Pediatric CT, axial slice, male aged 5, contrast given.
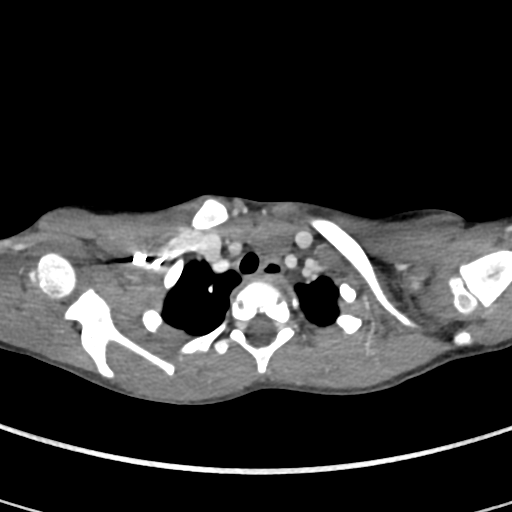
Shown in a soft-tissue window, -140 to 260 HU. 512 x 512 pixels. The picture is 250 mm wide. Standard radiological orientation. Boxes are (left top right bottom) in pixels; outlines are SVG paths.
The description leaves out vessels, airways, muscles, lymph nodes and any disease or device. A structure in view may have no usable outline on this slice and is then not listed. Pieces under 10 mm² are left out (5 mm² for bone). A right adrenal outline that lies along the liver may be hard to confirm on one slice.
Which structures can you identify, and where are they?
Spinal canal: outline M262 314L268 316L275 322L276 329L274 335L267 342L255 343L247 337L246 327L248 322L253 317Z
Right lung: outline M193 262L205 263L216 276L232 271L239 277L238 283L231 288L227 296L228 304L221 322L206 333H191L169 323L163 315L168 295L178 283L184 269Z; 8.5 cm²
Left lung: outline M321 277L329 279L337 290V296L335 299L337 315L331 322L324 324H319L308 318L300 303V297L296 290V287L299 284H311Z; 3.5 cm²
Esophagus: (261 259 284 278)
Bones: outline M48 254H55L64 259L73 270L75 279L74 285L72 289L64 295H55L59 294L60 291L54 286L52 289L48 290L49 292L44 291L39 284L40 279L38 276V264L40 260Z; outline M89 289L93 290L107 305L110 318L117 331L150 354L171 364L174 368L171 375L141 354L114 340H109L105 345V362L113 375L108 377L98 370L93 358L82 345L81 323L76 319H67L65 317L69 307Z; (143 310 161 331); (164 262 183 288); outline M223 324L224 328L212 340L205 351L196 350L191 353H185L182 351V348L187 343L196 338L209 334Z; outline M209 199L220 203L225 208L227 217L221 223L212 226L208 229L195 228L192 224L194 216L204 203Z; (215 341 227 353); outline M281 327L290 328L293 331V334L288 340L272 353L267 361L265 371L263 372L258 371V366L255 357L240 343L230 337V334L233 330L239 329L245 338V342L248 345L256 349L264 348L270 345L275 340Z; outline M253 282H263L278 292L279 295L276 303L279 304L284 301L289 312V316L286 321L279 323L265 312L260 311L259 308L254 315L247 320L237 319L233 315L232 305L238 294Z; (293 299 296 305); outline M316 220H324L335 224L361 248L386 300L395 310L405 317L410 324L402 322L379 301L370 285L357 268L312 224V222Z; (337 314 361 333); (340 283 355 302); outline M502 250L510 251V282L488 306H485L476 298V304L470 311H460L454 304V294L449 283L450 280L462 277L460 273L461 266L485 255Z; (456 332 469 343)
Skin surface: outline M206 194L260 201L311 202L358 214H389L422 208L444 210L474 219L509 214L510 347L447 363L374 393L318 395L270 388L213 405H176L133 397L38 359L1 350L2 236L17 232L43 214L62 206L93 204L142 211Z